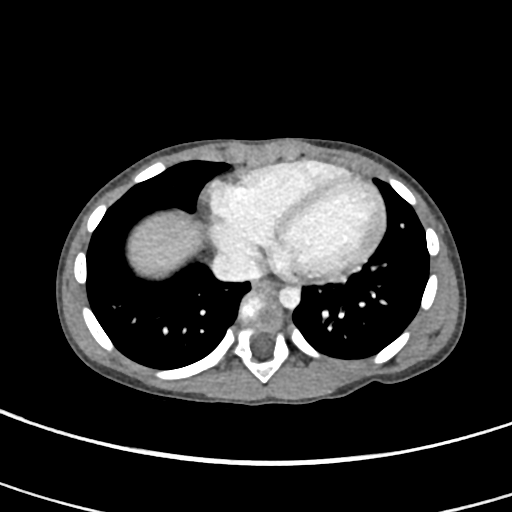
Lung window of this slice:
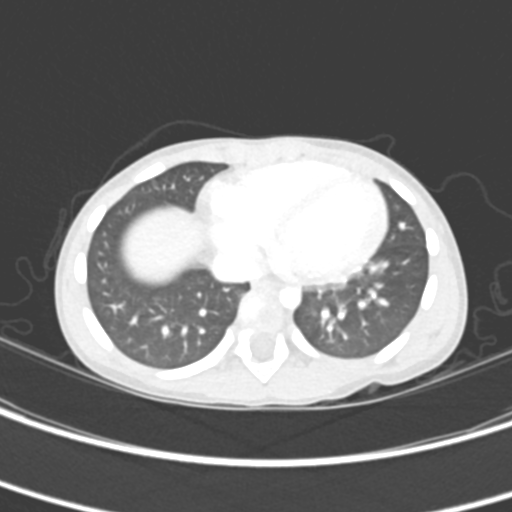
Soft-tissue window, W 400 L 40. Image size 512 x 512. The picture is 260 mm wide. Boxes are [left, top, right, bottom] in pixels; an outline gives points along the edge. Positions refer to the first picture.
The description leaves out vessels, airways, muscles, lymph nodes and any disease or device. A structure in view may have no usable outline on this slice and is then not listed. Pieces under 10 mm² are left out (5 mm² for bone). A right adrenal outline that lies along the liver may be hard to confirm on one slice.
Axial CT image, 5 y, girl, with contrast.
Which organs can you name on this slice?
Right lung, liver, heart, spinal canal, esophagus and left lung.
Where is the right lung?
Outline 198,161 220,162 227,167 204,183 195,198 193,210 168,205 138,217 127,228 121,243 125,267 134,278 149,284 169,282 188,268 206,268 219,282 246,282 249,288 239,298 233,322 206,355 180,367 163,369 129,357 104,330 88,298 86,258 92,235 104,215 130,189 177,164; 42.1 cm².
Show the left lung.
Outline 377,180 389,185 415,213 425,234 427,280 415,314 394,339 364,357 336,357 319,351 304,336 293,315 305,290 316,290 319,298 328,289 343,288 351,278 360,276 364,269 372,274 388,265 386,261 371,261 388,231 388,208 with a hole 371,288 388,304 381,306 370,301 360,310 357,302 367,297 with a hole 340,303 346,309 342,320 336,317 with a hole 324,307 330,311 331,318 336,318 331,333 321,325 319,313; 27.1 cm².
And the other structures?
- Liver: outline 169,211 184,212 198,222 204,235 203,247 169,275 162,278 144,277 132,268 128,260 126,252 128,238 135,226 144,218; 10.3 cm²
- Heart: outline 294,160 340,166 372,183 385,210 385,228 378,244 361,266 338,281 294,284 276,274 240,280 219,279 212,270 214,255 199,211 200,193 224,174; 48.9 cm²
- Spinal canal: [253, 335, 273, 357]
- Esophagus: [253, 280, 274, 293]
- Bones: [74, 253, 85, 282]; outline 85,308 87,308 92,313 109,339 111,343 110,349 106,349 100,345 92,335 83,316 83,310; [87, 205, 105, 231]; [135, 163, 164, 181]; outline 228,330 231,330 233,335 233,341 218,361 212,366 195,374 182,378 164,379 157,375 160,372 182,368 203,359 219,345 225,337; outline 246,330 251,331 248,339 249,348 251,352 249,360 251,362 259,364 271,361 274,358 276,340 279,335 283,337 283,340 287,348 286,357 281,362 278,368 264,382 250,370 245,364 244,360 235,352 239,344 238,336 242,331; [242, 298, 260, 316]; [292, 329, 317, 356]; outline 405,333 408,334 408,338 396,353 385,361 379,363 375,361 377,355 384,348; [390, 179, 415, 203]; [422, 275, 437, 309]; [426, 228, 439, 254]
- Skin surface: outline 268,138 315,138 361,146 396,164 423,188 449,228 463,271 465,317 452,350 433,367 402,381 372,384 343,397 312,403 262,406 193,403 159,397 122,385 88,366 68,342 56,302 60,255 84,207 111,180 160,150 205,140